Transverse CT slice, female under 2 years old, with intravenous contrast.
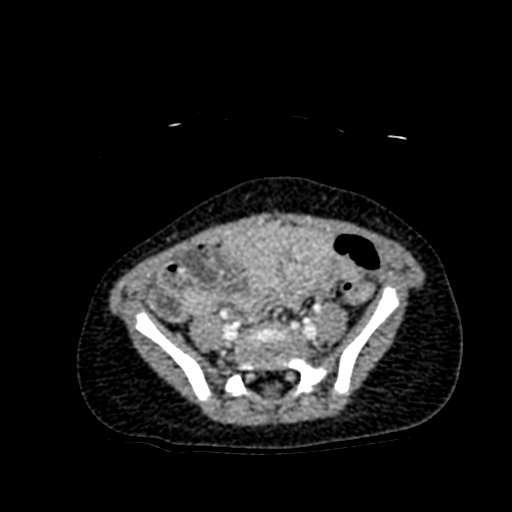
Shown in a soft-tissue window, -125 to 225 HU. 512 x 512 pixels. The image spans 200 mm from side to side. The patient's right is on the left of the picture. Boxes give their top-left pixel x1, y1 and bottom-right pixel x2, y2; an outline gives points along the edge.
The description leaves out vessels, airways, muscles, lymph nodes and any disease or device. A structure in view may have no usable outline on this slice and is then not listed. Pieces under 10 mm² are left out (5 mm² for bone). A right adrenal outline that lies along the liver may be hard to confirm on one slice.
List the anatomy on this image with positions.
| Structure | Location |
|---|---|
| Small bowel | outline [272, 219, 289, 220, 332, 234, 330, 251, 337, 268, 337, 281, 331, 295, 312, 294, 296, 311, 275, 305, 260, 318, 244, 322, 223, 309, 193, 313, 177, 292, 156, 282, 159, 268, 183, 250] |
| Large bowel | x1=145 y1=287 x2=187 y2=324; outline [340, 232, 354, 232, 368, 238, 375, 244, 381, 258, 381, 269, 378, 274, 374, 275, 367, 272, 363, 278, 375, 284, 376, 289, 373, 295, 357, 305, 348, 305, 340, 292, 339, 283, 341, 278, 338, 260, 332, 250, 332, 242] |
| Bone | outline [143, 312, 167, 340, 193, 359, 199, 366, 209, 390, 209, 395, 205, 399, 202, 400, 197, 396, 186, 373, 173, 357, 157, 342, 137, 329, 137, 315]; x1=226 y1=375 x2=246 y2=395; x1=288 y1=359 x2=325 y2=393; outline [387, 287, 392, 288, 395, 291, 398, 304, 374, 329, 360, 348, 351, 369, 348, 388, 345, 392, 341, 393, 335, 388, 335, 383, 339, 373, 341, 356, 344, 350, 368, 324, 382, 298, 384, 290] |
| Body surface (skin) | outline [271, 175, 304, 176, 365, 194, 404, 219, 432, 245, 449, 277, 464, 333, 463, 361, 452, 396, 436, 415, 418, 426, 352, 447, 299, 454, 207, 453, 155, 439, 139, 440, 109, 429, 87, 408, 75, 369, 78, 337, 98, 281, 127, 250, 198, 202, 243, 180] |